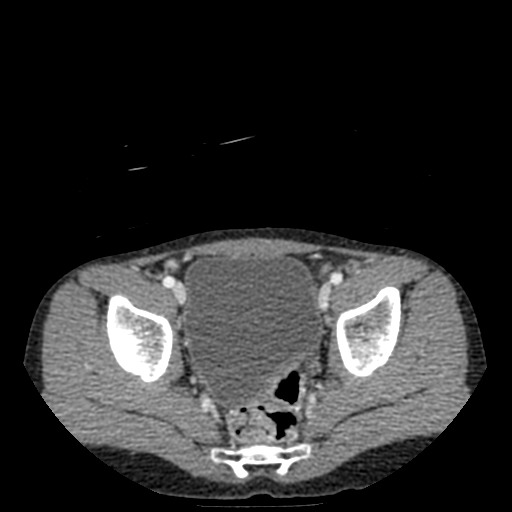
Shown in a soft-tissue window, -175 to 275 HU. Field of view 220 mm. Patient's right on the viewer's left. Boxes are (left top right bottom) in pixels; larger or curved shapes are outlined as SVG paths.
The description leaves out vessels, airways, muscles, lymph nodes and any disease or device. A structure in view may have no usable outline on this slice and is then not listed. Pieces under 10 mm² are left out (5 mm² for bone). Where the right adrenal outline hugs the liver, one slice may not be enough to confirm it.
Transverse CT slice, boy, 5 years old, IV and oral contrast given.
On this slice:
| Organ or tissue | Where |
|---|---|
| Small intestine | (163 258 181 273) |
| Urinary bladder | outline M274 256L293 258L303 265L321 320L320 336L249 396L220 405L198 372L186 340L187 270L194 262L206 258Z |
| Rectum | outline M245 402L274 403L296 410L303 418L298 438L290 444H232L225 436L226 420L229 412L235 406Z |
| Large intestine | (266 362 305 408); (319 261 332 278) |
| Skeleton | outline M115 295L125 297L134 307L165 320L169 325L172 334L170 357L165 371L153 381L146 382L139 375L126 371L118 363L110 347L107 314L110 300Z; outline M302 444L309 446L308 455L293 461L283 474H280L277 471L281 466L280 462L244 463L242 467L247 474L244 477H239L229 464L223 460L215 461L212 458V450L214 449L219 451L231 450L236 452L243 448L263 445L279 447L285 450Z; outline M385 287H394L399 293L400 320L396 341L382 365L369 375L356 376L346 368L342 360L337 342L336 324L342 313L372 300Z |
| Outer skin contour | outline M264 226L303 228L396 246L436 262L461 286L475 313L484 354L480 376L456 414L428 444L396 469L361 487L299 499L210 500L157 491L97 456L64 425L44 399L26 362V343L35 312L45 294L61 277L91 260L209 230Z |